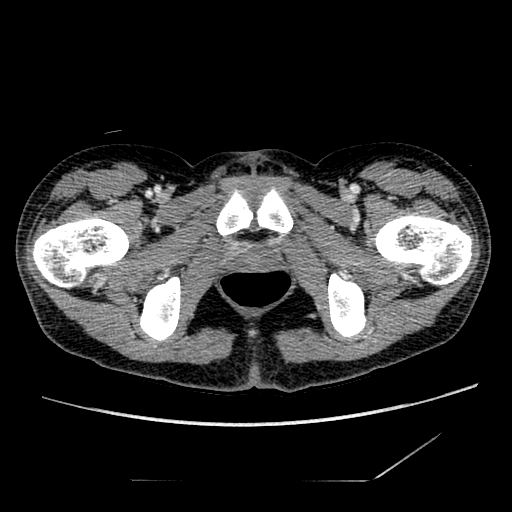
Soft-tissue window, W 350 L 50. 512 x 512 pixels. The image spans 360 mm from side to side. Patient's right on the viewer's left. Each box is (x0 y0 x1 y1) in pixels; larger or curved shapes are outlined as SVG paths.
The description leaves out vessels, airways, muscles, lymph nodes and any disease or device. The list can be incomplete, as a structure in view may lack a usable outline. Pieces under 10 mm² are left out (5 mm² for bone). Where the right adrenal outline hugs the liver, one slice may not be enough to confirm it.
Axial CT, male, 14 years old, with intravenous and oral contrast.
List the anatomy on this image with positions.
The right proximal femur is at outline M92 219L106 220L123 230L128 241L125 253L114 262L85 267V278L78 285L63 287L52 283L42 274L34 259L36 241L48 231L64 224Z; 22.1 cm². The rectum is at outline M233 270H285L293 276L294 282L291 291L280 302L260 313L247 314L231 306L225 300L217 285V279L220 275Z; 13.3 cm². Prostate at (228 243 277 269); 5.6 cm². Left proximal femur at outline M401 217H421L448 222L466 234L471 241V252L463 272L449 283L434 284L424 280L420 275L425 267L423 264L395 261L381 254L376 247L379 231L387 223Z; 22.5 cm². Other bones at (140 277 180 340); (216 192 253 235); (257 190 293 232); (327 274 365 336). The skin surface is at outline M373 142L411 144L437 154L465 176L483 205L491 240L487 273L465 322L444 344L343 383L293 392L265 389L204 391L127 375L76 357L57 347L40 327L18 272L16 233L32 191L68 156L101 144H137L161 148L191 162L221 152L260 149H279L307 160H318L342 148Z.